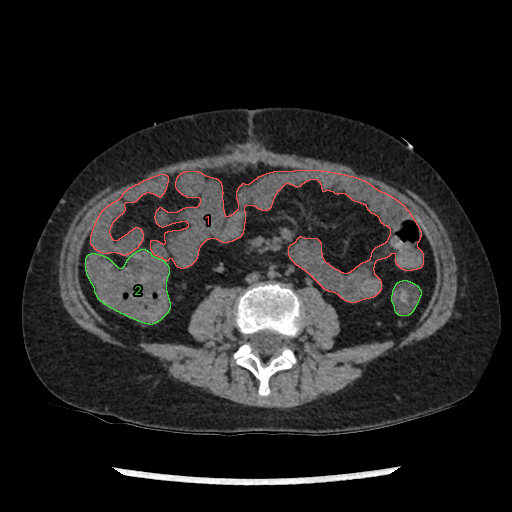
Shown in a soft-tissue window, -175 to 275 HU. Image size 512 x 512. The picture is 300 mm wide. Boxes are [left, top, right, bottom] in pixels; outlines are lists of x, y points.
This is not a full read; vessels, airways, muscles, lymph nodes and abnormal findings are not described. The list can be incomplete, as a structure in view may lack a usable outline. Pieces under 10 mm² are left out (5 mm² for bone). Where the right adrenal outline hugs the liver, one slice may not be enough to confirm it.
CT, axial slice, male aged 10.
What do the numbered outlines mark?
1: small intestine
2: large intestine
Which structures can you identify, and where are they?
[{"structure": "large intestine", "location": ["outline 140,249 147,250 169,267 166,290 170,308 160,320 152,324 138,321 100,301 85,270 85,258 88,254 103,255 121,268 129,256", "[391, 280, 421, 315]"]},
{"structure": "small intestine", "location": ["outline 159,174 168,176 164,193 159,197 147,192 134,202 126,202 124,204 125,210 112,223 109,230 111,237 117,240 133,228 140,228 143,233 143,239 138,247 125,255 116,252 102,253 96,250 90,244 90,235 100,212 117,200 128,188", "outline 294,170 321,170 353,176 395,198 409,211 421,231 417,246 423,253 422,266 404,270 396,264 394,253 378,259 373,269 381,281 380,291 373,297 356,302 346,301 324,289 290,259 290,244 299,236 317,238 324,260 347,273 370,258 372,250 387,240 390,229 364,204 344,193 322,191 316,179 307,180 297,187 286,183 267,210 246,205 241,236 228,242 207,239 200,246 196,260 187,267 177,267 171,258 166,261 151,251 151,240 163,244 165,232 188,225 181,221 161,227 154,218 156,210 161,207 168,212 176,212 185,207 196,207 200,202 198,197 187,197 176,189 175,181 180,173 198,171 218,179 222,185 224,213 228,216 238,208 236,191 242,183 248,184 269,172"]},
{"structure": "bones", "location": ["outline 244,345 247,345 250,348 250,353 259,360 260,365 263,368 267,367 274,359 279,357 284,350 289,350 295,359 291,367 280,369 274,372 268,378 267,387 269,392 266,395 261,395 259,393 260,380 249,369 236,362 237,359 234,357 234,355", "[238, 285, 299, 335]"]},
{"structure": "skin surface", "location": ["outline 273,106 310,108 373,126 410,146 448,186 481,242 499,302 497,337 473,388 457,403 429,415 376,429 331,435 205,435 161,431 80,411 57,398 40,380 28,358 22,330 22,296 36,244 67,188 95,157 142,128 207,110"]}]